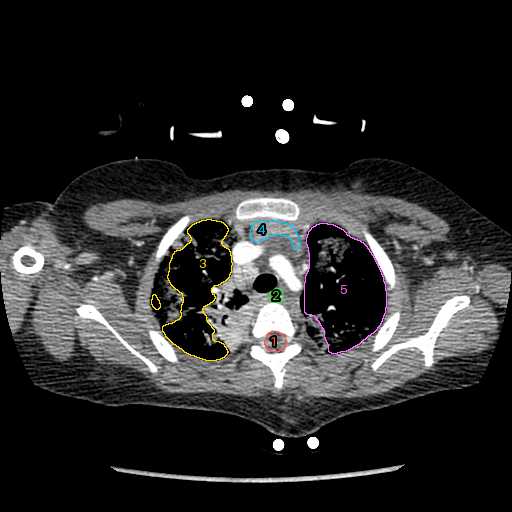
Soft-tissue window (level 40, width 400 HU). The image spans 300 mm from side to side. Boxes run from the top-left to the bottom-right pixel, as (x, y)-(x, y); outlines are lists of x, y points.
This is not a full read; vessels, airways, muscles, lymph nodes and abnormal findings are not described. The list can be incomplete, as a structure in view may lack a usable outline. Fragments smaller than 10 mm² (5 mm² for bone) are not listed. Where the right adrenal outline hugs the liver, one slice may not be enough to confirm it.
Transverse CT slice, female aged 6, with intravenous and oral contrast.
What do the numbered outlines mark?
1: vertebral canal
2: esophagus
3: right lung
4: thymus
5: left lung
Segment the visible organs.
Vertebral canal: (264, 331)-(286, 352). Right lung at (151, 294)-(160, 309); outline (206, 219) (221, 221) (227, 226) (228, 231) (221, 242) (229, 249) (232, 262) (229, 277) (211, 289) (215, 298) (202, 309) (214, 329) (212, 338) (223, 343) (228, 351) (224, 357) (216, 360) (205, 360) (184, 352) (162, 331) (163, 325) (180, 317) (183, 301) (182, 294) (167, 278) (172, 254) (190, 241) (187, 229). Left lung: outline (319, 223) (333, 224) (363, 242) (381, 271) (386, 290) (385, 313) (377, 329) (359, 344) (337, 353) (328, 351) (319, 322) (304, 312) (304, 282) (309, 267) (306, 237) (311, 227). Thymus at outline (259, 220) (274, 220) (289, 224) (294, 228) (298, 235) (300, 243) (299, 247) (294, 248) (289, 238) (279, 234) (271, 235) (259, 241) (252, 240) (250, 238) (251, 226). The esophagus is at (268, 288)-(283, 302). The bone is at (13, 246)-(43, 273); outline (83, 305) (90, 305) (94, 307) (125, 342) (144, 358) (149, 360) (156, 367) (155, 371) (152, 371) (141, 358) (128, 349) (115, 334) (104, 324) (93, 318) (81, 317) (77, 311) (77, 308); outline (151, 332) (158, 333) (170, 345) (175, 360) (170, 361) (159, 352) (150, 336); outline (183, 218) (187, 218) (187, 223) (184, 228) (164, 251) (160, 255) (157, 255) (158, 247) (164, 236) (172, 227); (238, 198)-(299, 220); outline (292, 344) (297, 344) (300, 349) (298, 353) (291, 357) (283, 365) (283, 381) (281, 386) (277, 387) (275, 385) (276, 379) (271, 368) (252, 356) (252, 347) (259, 346) (267, 354) (279, 354); (253, 304)-(293, 337); outline (367, 235) (377, 243) (389, 260) (395, 276) (395, 282) (392, 285) (388, 281) (378, 263) (366, 238); outline (456, 296) (466, 296) (469, 299) (469, 302) (465, 307) (455, 312) (448, 320) (447, 324) (439, 332) (433, 344) (431, 357) (432, 362) (429, 365) (426, 365) (424, 353) (418, 347) (413, 346) (397, 350) (376, 369) (373, 368) (372, 365) (374, 362) (384, 352) (393, 346) (405, 343) (412, 338) (418, 338) (425, 335) (429, 331) (441, 308) (448, 300); outline (395, 314) (398, 315) (398, 320) (391, 337) (382, 347) (379, 349) (375, 349) (374, 348) (376, 343) (376, 336) (382, 326). The body surface (skin) is at outline (133, 158) (166, 161) (199, 178) (276, 168) (331, 171) (367, 158) (402, 162) (433, 177) (510, 232) (510, 299) (482, 373) (466, 387) (353, 413) (329, 423) (311, 440) (284, 442) (277, 441) (255, 423) (226, 413) (155, 405) (101, 405) (44, 389) (34, 381) (22, 359) (1, 300) (1, 216) (15, 204) (55, 197) (92, 168).